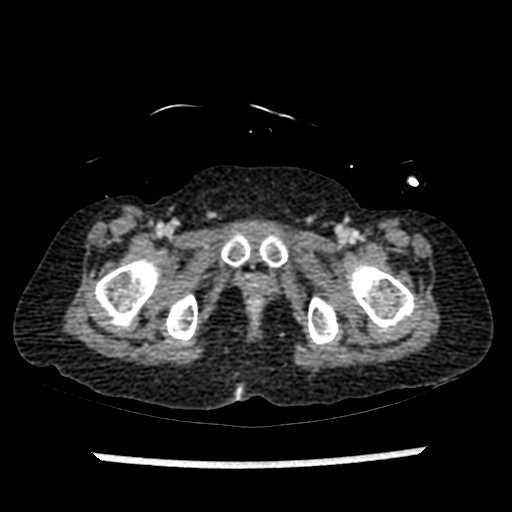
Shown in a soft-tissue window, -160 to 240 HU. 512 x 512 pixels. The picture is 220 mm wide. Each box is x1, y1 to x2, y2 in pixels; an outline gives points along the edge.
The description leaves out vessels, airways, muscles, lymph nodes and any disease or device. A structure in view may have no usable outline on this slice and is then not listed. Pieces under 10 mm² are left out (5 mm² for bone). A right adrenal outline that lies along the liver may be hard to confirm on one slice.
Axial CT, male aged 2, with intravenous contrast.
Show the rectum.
At x1=246 y1=296 x2=266 y2=313.
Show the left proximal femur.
Outline [365, 266, 376, 268, 390, 276, 411, 294, 413, 299, 411, 312, 405, 314, 395, 325, 378, 325, 356, 297, 351, 285, 350, 275, 354, 269].
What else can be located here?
- Right proximal femur: x1=96 y1=261 x2=156 y2=326
- Other bones: x1=166 y1=295 x2=197 y2=340; x1=222 y1=235 x2=250 y2=265; x1=260 y1=236 x2=287 y2=266; x1=308 y1=297 x2=337 y2=343
- Skin surface: outline [221, 165, 289, 166, 311, 170, 336, 181, 368, 206, 412, 208, 446, 224, 469, 253, 491, 309, 492, 335, 481, 361, 465, 375, 441, 385, 340, 403, 287, 407, 248, 400, 213, 410, 185, 411, 96, 393, 24, 356, 14, 334, 18, 302, 52, 239, 73, 214, 112, 196, 157, 198, 177, 189, 200, 172]